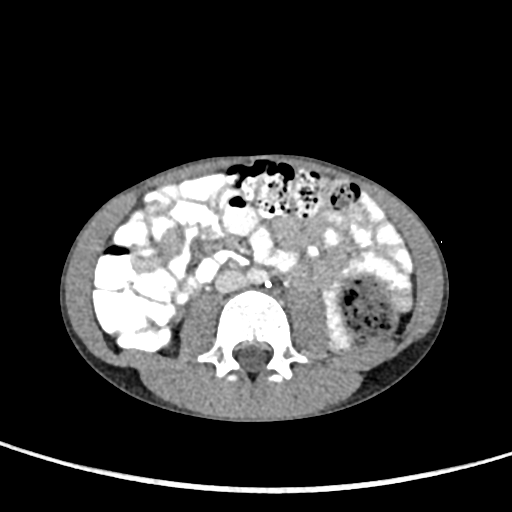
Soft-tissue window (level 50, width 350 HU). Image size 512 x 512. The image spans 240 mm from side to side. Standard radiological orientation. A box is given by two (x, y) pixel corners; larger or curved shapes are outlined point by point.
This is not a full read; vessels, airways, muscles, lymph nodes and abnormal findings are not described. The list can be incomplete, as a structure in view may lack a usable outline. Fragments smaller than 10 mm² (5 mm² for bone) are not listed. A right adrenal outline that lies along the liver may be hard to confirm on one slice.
Axial CT, 5 y, boy, with contrast.
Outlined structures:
- Large bowel: outline (254, 158) (283, 160) (337, 178) (354, 180) (362, 189) (361, 198) (347, 209) (323, 209) (307, 220) (294, 215) (264, 218) (251, 202) (231, 187) (220, 188) (206, 201) (181, 198) (168, 205) (147, 206) (144, 209) (150, 217) (147, 238) (154, 254) (139, 256) (133, 252) (130, 265) (138, 277) (169, 296) (163, 307) (171, 337) (164, 348) (155, 352) (117, 345) (100, 326) (92, 297) (96, 261) (117, 227) (141, 207) (147, 190) (169, 182) (212, 174) (230, 163) (248, 162); outline (358, 274) (371, 276) (383, 287) (391, 301) (398, 321) (398, 328) (394, 333) (364, 345) (359, 345) (354, 341) (340, 311) (341, 289) (352, 277)
- Small bowel: outline (224, 188) (237, 191) (262, 219) (292, 216) (303, 222) (324, 210) (344, 212) (358, 204) (363, 193) (367, 193) (395, 226) (410, 253) (413, 270) (410, 309) (399, 313) (387, 290) (372, 274) (353, 274) (342, 284) (338, 294) (339, 313) (353, 346) (335, 355) (329, 346) (323, 294) (319, 289) (285, 288) (266, 267) (259, 264) (244, 267) (228, 259) (213, 281) (204, 284) (199, 295) (186, 303) (183, 315) (171, 327) (165, 310) (171, 296) (138, 275) (132, 267) (132, 254) (141, 258) (156, 255) (149, 238) (152, 217) (146, 208) (168, 207) (178, 200) (205, 203)
- Bone: outline (247, 291) (270, 296) (285, 315) (291, 346) (304, 358) (303, 361) (290, 363) (291, 374) (288, 378) (277, 381) (273, 379) (276, 372) (269, 367) (269, 363) (274, 350) (267, 342) (255, 338) (240, 341) (233, 347) (231, 354) (237, 367) (223, 375) (217, 373) (216, 366) (211, 361) (202, 361) (199, 358) (214, 346) (226, 304) (235, 296)
- Body surface (skin): outline (271, 152) (303, 154) (307, 158) (340, 166) (389, 190) (418, 215) (441, 251) (448, 279) (445, 316) (432, 345) (408, 373) (371, 398) (331, 413) (290, 421) (216, 421) (163, 409) (122, 391) (83, 358) (64, 323) (60, 283) (66, 258) (77, 235) (91, 216) (112, 197) (166, 169) (193, 160) (224, 157) (225, 154)